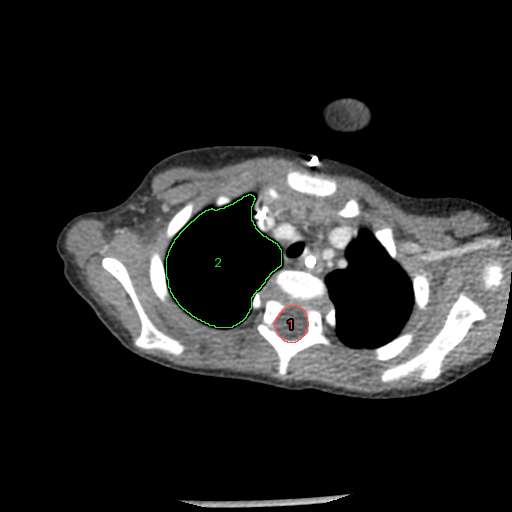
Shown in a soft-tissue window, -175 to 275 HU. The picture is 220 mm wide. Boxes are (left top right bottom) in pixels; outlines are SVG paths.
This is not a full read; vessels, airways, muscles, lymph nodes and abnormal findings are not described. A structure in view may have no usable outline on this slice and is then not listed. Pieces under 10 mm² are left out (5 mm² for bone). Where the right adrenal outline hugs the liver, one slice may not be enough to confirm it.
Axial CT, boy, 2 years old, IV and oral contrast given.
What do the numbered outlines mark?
1: spinal canal
2: right lung
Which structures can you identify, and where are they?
Right lung: outline M248 194L255 198L251 219L255 227L281 249V265L253 295L251 308L242 321L232 327H215L192 316L173 297L166 277V257L174 239L199 214L211 208H223Z
Spinal canal: (274 305 308 342)
Esophagus: (300 249 321 272)
Left lung: outline M362 230L369 232L405 273L413 294L411 310L402 327L391 339L376 347H354L340 338L336 306L326 283L330 273L347 268L346 250Z
Bones: outline M107 257L116 259L126 269L131 285L147 318L159 332L176 341L182 347V350L178 354L158 347L146 348L136 344V341L141 334V320L132 298L121 282L102 265L103 259Z; (150 254 166 299); (167 205 191 236); (218 197 227 203); (254 296 259 307); outline M271 300L276 301L283 306L267 327L280 338L287 341H294L303 337L308 332V311L313 310L318 312L320 315L321 335L327 341V343H315L298 351L289 359L285 372L282 374L280 373V358L277 351L258 329V326L260 325H267L264 321V314L266 311V304Z; (270 190 276 197); (276 271 323 299); (288 172 335 196); (326 311 334 325); (339 200 358 217); (376 228 395 256); (377 335 411 360); outline M460 295L465 296L477 305L485 316L482 319L474 320L461 341L443 357L439 373L433 378L424 379L421 376L423 370L417 368L405 375L384 381L382 379L384 372L408 362L420 354L432 342L444 327L447 317Z; (414 275 428 307); (484 265 501 287)
Skin surface: outline M222 145L276 146L331 158L354 166L402 192L465 199L509 221L510 306L486 360L464 377L440 389L409 397L378 399L188 373L150 361L122 344L71 285L60 258L62 232L77 217L121 201L164 159L186 150Z; (329 101 363 129)